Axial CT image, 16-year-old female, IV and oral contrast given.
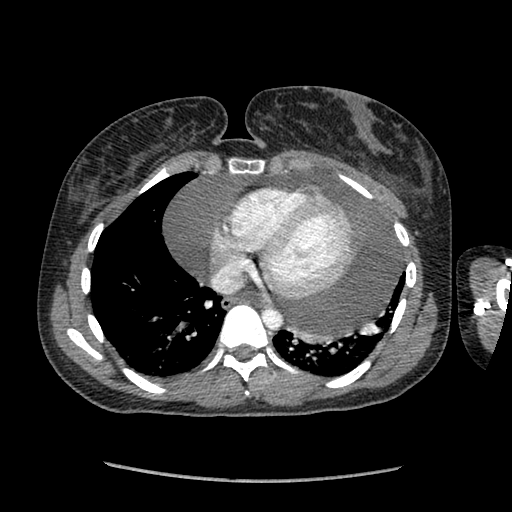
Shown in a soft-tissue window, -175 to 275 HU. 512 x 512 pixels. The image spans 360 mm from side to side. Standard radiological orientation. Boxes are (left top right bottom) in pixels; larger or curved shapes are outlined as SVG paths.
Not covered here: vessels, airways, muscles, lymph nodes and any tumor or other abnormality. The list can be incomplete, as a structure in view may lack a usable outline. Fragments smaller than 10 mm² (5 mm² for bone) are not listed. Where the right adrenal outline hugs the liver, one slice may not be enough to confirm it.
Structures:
| Structure | Location |
|---|---|
| Spinal canal | (232 345 255 359) |
| Right lung | outline M184 172H191L194 176L173 194L165 206L161 215V237L174 262L200 288H208L219 297L218 306L224 313L213 345L198 363L187 368L177 359V366L167 370L160 363L156 369L143 370L132 365L130 357L123 355L106 336L94 313V254L102 233L139 196L161 181Z with a hole M212 298L216 307L205 310L203 301Z with a hole M153 315H160L162 319L150 323L148 320Z with a hole M182 318L196 326L198 335L187 342L184 335L179 334L167 351L153 353L155 347L165 343L159 331L169 333Z |
| Left lung | outline M396 289L400 291L399 298L388 329L371 352L355 367L343 374L325 377L300 369L281 357L273 345L272 339L280 330L290 332L296 340L323 345L355 334H376L380 330L376 323L385 313Z |
| Heart | outline M268 178H294L319 184L334 192L353 214L358 227L357 252L345 276L329 289L297 300H271L245 292L229 276L219 248L222 213L241 188Z |
| Esophagus | (221 296 239 308) |
| Right breast | outline M186 96H206L222 105L227 114V124L221 137L210 145L182 151L165 160L107 205L82 232L70 234L61 229L56 221L58 195L68 170L87 144L110 124L131 112L156 102Z |
| Left breast | outline M292 86H323L355 92L381 102L406 118L425 137L441 163L447 188L445 207L434 214L420 213L384 183L344 161L323 153L299 149L273 150L260 144L245 122L250 101L264 90Z |
| Skeleton | outline M70 328L78 331L85 341L101 355V359L97 360L84 349L73 342L67 333L68 329Z; (81 268 89 293); outline M99 224H102L103 227L94 248L90 251L88 250L89 237L94 228Z; outline M89 315L93 316L97 321L102 332V341H99L90 329L88 324Z; outline M125 368L130 369L149 382L158 385L161 388H163L164 391L160 394H153L142 389L127 377L124 372Z; outline M163 168L166 169L168 175L160 179L144 191L140 192L143 186Z; outline M220 348L223 349L221 357L212 367L206 369Z; (220 305 268 348); outline M259 353H262L264 355L266 365L255 367L249 373V378L246 381L236 370L223 364L224 356L227 354L233 356L239 362L245 363L250 361L254 356Z; (229 158 264 173); outline M268 347L279 359L289 366L294 373L274 363L267 353L266 349Z; outline M365 361L369 363V367L358 378L348 385L337 388H332L327 385L332 380L349 373Z; outline M340 175L348 177L357 182L364 187L372 196L370 198L366 197L346 183L340 177Z; outline M402 299H405L406 301L404 312L395 330L390 332L392 328L391 326L394 312Z; (394 223 409 245); (406 262 416 287); (495 278 509 297) |
| Outer skin contour | outline M282 86H326L348 90L377 100L399 113L429 142L445 172L451 200L453 249L459 253L484 245L510 248V299L489 357L483 362L474 360L460 337L453 333L435 366L408 390L381 403L343 411L263 417H195L120 413L85 399L58 375L46 357L36 313L38 280L48 227L60 186L71 164L99 132L117 119L144 106L173 98L204 96L215 100L228 114L229 133L240 136L246 129V109L251 100L264 90Z |